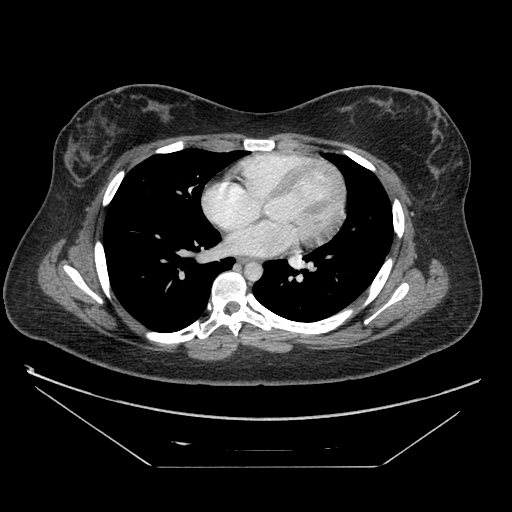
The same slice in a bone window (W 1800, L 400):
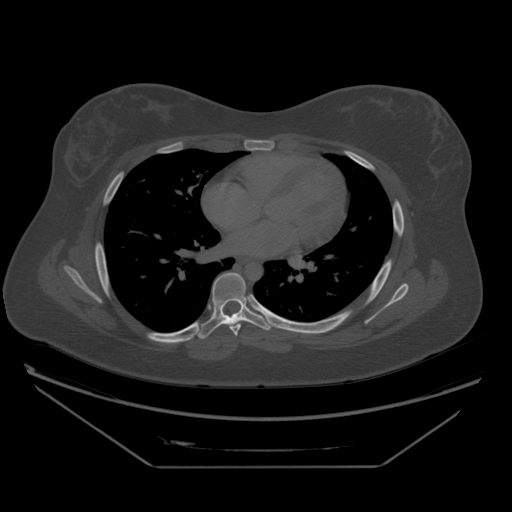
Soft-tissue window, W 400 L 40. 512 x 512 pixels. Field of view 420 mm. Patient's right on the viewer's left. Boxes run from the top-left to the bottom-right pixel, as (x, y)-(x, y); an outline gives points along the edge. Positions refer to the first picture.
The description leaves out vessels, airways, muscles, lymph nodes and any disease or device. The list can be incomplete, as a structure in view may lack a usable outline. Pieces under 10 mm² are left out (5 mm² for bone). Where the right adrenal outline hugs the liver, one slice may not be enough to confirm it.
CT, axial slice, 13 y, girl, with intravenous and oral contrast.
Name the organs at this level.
Spinal canal, right lung, left lung, heart, esophagus, right breast and left breast.
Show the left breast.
Outline (362, 86) (383, 86) (426, 94) (446, 113) (465, 143) (470, 162) (467, 188) (457, 203) (444, 208) (422, 207) (412, 198) (396, 171) (375, 154) (351, 143) (297, 133) (284, 127) (282, 116) (285, 110) (332, 92).
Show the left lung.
Outline (327, 154) (346, 156) (377, 178) (391, 206) (393, 235) (371, 282) (351, 302) (322, 319) (297, 321) (263, 305) (254, 295) (253, 287) (264, 274) (264, 263) (269, 260) (285, 260) (297, 272) (290, 274) (287, 280) (302, 282) (304, 270) (314, 272) (317, 269) (314, 262) (305, 257) (330, 241) (342, 227) (350, 197) (344, 175) (326, 158) with a hole (328, 253) (333, 257) (326, 260) (324, 257).
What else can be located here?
- Spinal canal: (224, 301)-(239, 312)
- Right lung: outline (187, 148) (219, 153) (240, 150) (244, 154) (219, 170) (201, 190) (201, 211) (219, 233) (220, 239) (207, 248) (194, 240) (197, 250) (181, 247) (175, 253) (181, 259) (192, 258) (197, 264) (219, 262) (225, 258) (234, 261) (229, 269) (215, 276) (205, 307) (194, 321) (175, 331) (155, 331) (132, 315) (112, 288) (104, 250) (104, 222) (108, 206) (135, 166) (156, 154) (171, 154) with a hole (190, 185) (195, 186) (191, 195) (187, 192) with a hole (162, 257) (168, 261) (165, 264) (159, 261) with a hole (178, 267) (186, 274) (184, 280) (177, 277) with a hole (170, 279) (172, 284) (165, 291) (165, 285)
- Heart: outline (272, 151) (308, 154) (330, 162) (344, 181) (346, 204) (343, 219) (329, 239) (302, 253) (285, 257) (231, 253) (225, 249) (222, 234) (202, 208) (204, 188) (219, 172) (241, 158)
- Esophagus: (237, 257)-(248, 263)
- Right breast: outline (135, 84) (172, 88) (216, 104) (221, 109) (219, 129) (213, 133) (172, 136) (131, 147) (115, 160) (94, 191) (75, 192) (60, 185) (54, 176) (53, 150) (61, 131) (93, 99)
- Skeleton: outline (64, 266) (68, 266) (74, 269) (79, 274) (86, 286) (100, 298) (101, 302) (100, 303) (97, 301) (78, 286) (64, 269); outline (98, 243) (101, 245) (103, 249) (105, 268) (108, 278) (109, 296) (105, 293) (102, 287) (96, 268) (95, 247); outline (120, 172) (123, 173) (123, 176) (112, 197) (105, 204) (103, 202) (103, 199) (106, 190) (110, 182); outline (230, 272) (235, 272) (243, 278) (245, 296) (251, 294) (266, 309) (287, 320) (313, 323) (344, 311) (350, 313) (334, 328) (321, 333) (304, 334) (273, 326) (265, 330) (242, 320) (239, 322) (241, 325) (237, 335) (226, 324) (221, 324) (204, 338) (195, 334) (188, 340) (176, 343) (158, 342) (148, 337) (148, 334) (153, 332) (167, 334) (182, 330) (195, 322) (199, 325) (206, 322) (214, 310) (212, 302) (214, 282) with a hole (229, 301) (236, 301) (240, 305) (240, 308) (230, 316) (223, 312) (223, 307); outline (180, 141) (182, 143) (180, 149) (169, 152) (157, 151) (158, 149) (164, 146); (244, 140)-(273, 150); outline (345, 150) (351, 151) (361, 156) (368, 161) (374, 168) (370, 169) (358, 163) (347, 155) (344, 152); outline (403, 283) (406, 283) (408, 285) (408, 290) (405, 295) (401, 299) (384, 308) (367, 323) (365, 323) (364, 322) (368, 318) (381, 309) (390, 300) (394, 292); outline (388, 260) (391, 261) (391, 267) (384, 284) (377, 295) (372, 300) (366, 303) (370, 295) (370, 290) (374, 279) (383, 265); (393, 200)-(404, 235)
- Outer skin contour: outline (131, 84) (170, 86) (245, 112) (277, 112) (335, 90) (369, 84) (407, 88) (433, 98) (459, 130) (471, 163) (465, 196) (465, 223) (481, 277) (481, 306) (471, 328) (452, 345) (406, 367) (366, 379) (299, 387) (213, 387) (207, 384) (192, 387) (148, 381) (103, 369) (21, 333) (8, 317) (2, 284) (18, 243) (46, 197) (58, 134) (89, 100)